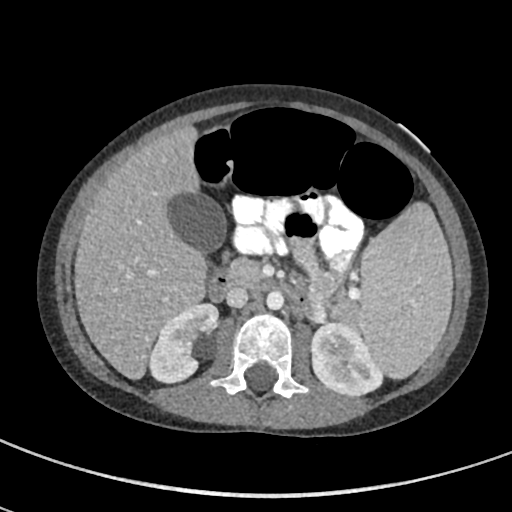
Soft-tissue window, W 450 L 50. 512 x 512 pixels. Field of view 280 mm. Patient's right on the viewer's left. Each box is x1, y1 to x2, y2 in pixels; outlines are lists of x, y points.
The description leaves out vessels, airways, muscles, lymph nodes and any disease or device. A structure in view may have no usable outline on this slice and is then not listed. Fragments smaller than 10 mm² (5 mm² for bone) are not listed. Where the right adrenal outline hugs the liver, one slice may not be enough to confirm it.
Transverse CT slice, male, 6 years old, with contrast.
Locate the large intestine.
Outline [265, 107, 296, 108, 348, 124, 355, 132, 355, 144, 361, 141, 377, 143, 407, 167, 414, 184, 411, 198, 393, 216, 371, 220, 358, 215, 343, 202, 337, 182, 330, 189, 285, 196, 257, 196, 233, 189, 226, 183, 210, 185, 202, 182, 193, 164, 193, 145, 197, 138, 211, 128, 226, 126, 241, 114].
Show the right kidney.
Outline [197, 304, 210, 304, 218, 311, 218, 316, 212, 326, 197, 333, 192, 338, 189, 354, 197, 360, 197, 368, 190, 376, 180, 381, 164, 382, 155, 379, 149, 368, 149, 360, 160, 331, 172, 319].
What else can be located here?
- Liver: outline [185, 125, 191, 125, 197, 132, 191, 148, 191, 164, 199, 187, 175, 192, 165, 205, 164, 216, 174, 235, 203, 256, 206, 264, 205, 292, 200, 301, 162, 326, 152, 344, 143, 375, 139, 379, 131, 379, 108, 362, 83, 325, 75, 293, 77, 245, 89, 206, 105, 182, 143, 147]
- Gallbladder: outline [186, 190, 200, 192, 209, 196, 219, 205, 223, 212, 226, 225, 225, 238, 222, 245, 214, 252, 207, 253, 188, 244, 176, 234, 168, 222, 166, 211, 169, 202, 177, 193]
- Duodenum: outline [219, 267, 228, 267, 236, 277, 245, 282, 250, 282, 256, 278, 275, 278, 290, 285, 303, 287, 307, 290, 308, 294, 307, 304, 302, 309, 296, 307, 277, 289, 271, 289, 255, 295, 250, 295, 247, 289, 240, 286, 231, 287, 226, 291, 222, 300, 214, 302, 208, 295, 208, 281, 211, 273]
- Pancreas: x1=231 y1=257 x2=260 y2=280; x1=330 y1=299 x2=359 y2=325
- Small intestine: outline [314, 191, 335, 196, 362, 220, 364, 226, 353, 260, 325, 304, 328, 320, 319, 324, 306, 317, 308, 276, 289, 253, 242, 253, 231, 240, 236, 224, 231, 205, 234, 195, 271, 199]
- Spinal canal: x1=244 y1=361 x2=274 y2=389
- Left kidney: outline [329, 323, 346, 324, 359, 335, 382, 375, 382, 381, 376, 388, 363, 395, 341, 394, 326, 386, 315, 374, 312, 366, 312, 339, 318, 328]
- Spleen: outline [420, 201, 426, 202, 433, 211, 447, 247, 453, 276, 451, 308, 445, 331, 430, 355, 410, 374, 394, 378, 381, 370, 370, 353, 360, 325, 362, 254, 374, 236, 406, 208]
- Skeleton: outline [261, 315, 272, 316, 287, 328, 291, 347, 290, 375, 297, 384, 305, 388, 304, 391, 294, 392, 288, 397, 277, 393, 274, 386, 278, 379, 278, 372, 270, 362, 262, 358, 258, 358, 244, 370, 245, 387, 243, 389, 230, 393, 223, 387, 212, 384, 214, 380, 224, 378, 233, 371, 237, 335, 246, 322]
- Outer skin contour: outline [237, 84, 318, 88, 347, 96, 377, 110, 407, 128, 427, 147, 467, 203, 481, 237, 487, 264, 485, 321, 477, 347, 463, 372, 437, 400, 419, 413, 376, 431, 343, 437, 296, 438, 253, 432, 173, 431, 135, 421, 101, 404, 72, 380, 52, 351, 38, 310, 36, 276, 46, 225, 66, 187, 97, 152, 140, 118, 184, 96]